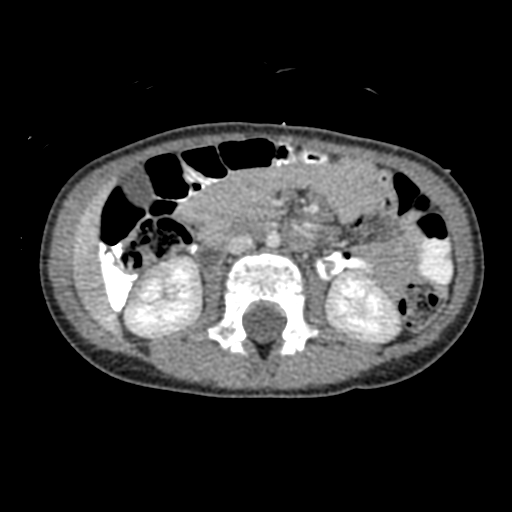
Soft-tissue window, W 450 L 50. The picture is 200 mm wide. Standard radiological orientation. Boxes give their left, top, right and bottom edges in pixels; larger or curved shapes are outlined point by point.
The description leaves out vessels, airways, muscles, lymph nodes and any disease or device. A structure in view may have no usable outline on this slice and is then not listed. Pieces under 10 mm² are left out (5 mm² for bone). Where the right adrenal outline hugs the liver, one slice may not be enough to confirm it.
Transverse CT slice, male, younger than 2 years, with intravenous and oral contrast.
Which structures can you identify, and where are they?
The liver is at outline (111, 176) (115, 178) (115, 181) (105, 194) (100, 207) (96, 243) (103, 289) (120, 329) (118, 335) (102, 328) (89, 315) (76, 293) (71, 271) (72, 244) (78, 220) (90, 198); 5.4 cm². Large intestine: outline (117, 182) (126, 196) (145, 208) (149, 216) (170, 216) (185, 224) (198, 244) (193, 255) (171, 255) (144, 270) (131, 287) (119, 315) (113, 311) (104, 287) (98, 251) (100, 213) (106, 195); outline (412, 279) (425, 280) (449, 289) (445, 306) (440, 315) (417, 335) (412, 335) (405, 329) (395, 303) (396, 298) (406, 283); 13.1 cm². Gallbladder at outline (134, 162) (139, 162) (141, 164) (141, 167) (147, 178) (151, 190) (151, 199) (146, 205) (131, 199) (127, 195) (122, 183) (116, 174) (116, 172) (119, 169); 1.5 cm². Right kidney: outline (182, 255) (194, 261) (200, 275) (202, 305) (198, 318) (187, 327) (159, 337) (145, 338) (134, 334) (124, 323) (123, 313) (135, 284) (151, 267); 7.6 cm². The small intestine is at outline (256, 136) (335, 157) (371, 160) (410, 175) (445, 219) (452, 247) (453, 281) (442, 285) (414, 276) (392, 299) (372, 278) (357, 269) (344, 269) (326, 283) (312, 265) (316, 254) (369, 241) (372, 239) (369, 236) (342, 231) (334, 241) (313, 241) (297, 252) (286, 245) (279, 231) (271, 229) (263, 239) (244, 231) (223, 247) (200, 247) (194, 231) (185, 221) (171, 214) (153, 215) (149, 212) (148, 206) (154, 194) (143, 166) (146, 158) (191, 146); 45.1 cm². Duodenum: outline (210, 247) (222, 248) (226, 251) (226, 254) (216, 271) (213, 274) (207, 276) (201, 270) (195, 258) (195, 254) (198, 250) (202, 248); 1.0 cm². Left kidney at outline (347, 270) (356, 271) (369, 278) (395, 308) (401, 324) (397, 333) (391, 338) (380, 343) (368, 343) (337, 329) (328, 321) (325, 306) (329, 289) (337, 276); 6.0 cm². Bones: outline (263, 253) (287, 258) (297, 268) (301, 285) (299, 293) (303, 296) (302, 318) (310, 330) (317, 331) (305, 340) (303, 349) (292, 354) (281, 353) (285, 341) (282, 333) (287, 323) (285, 312) (278, 303) (261, 298) (252, 301) (242, 314) (245, 337) (241, 346) (244, 353) (224, 348) (209, 336) (208, 330) (224, 318) (227, 282) (234, 264) (245, 256). Skin surface at outline (219, 123) (298, 125) (333, 130) (407, 148) (443, 167) (456, 180) (471, 204) (484, 257) (483, 280) (476, 307) (455, 342) (428, 367) (402, 381) (303, 398) (221, 398) (150, 388) (113, 377) (78, 353) (56, 325) (40, 280) (42, 235) (58, 192) (76, 171) (108, 152) (172, 130).